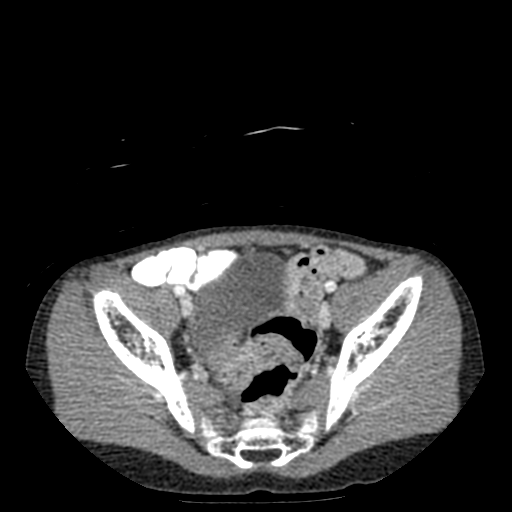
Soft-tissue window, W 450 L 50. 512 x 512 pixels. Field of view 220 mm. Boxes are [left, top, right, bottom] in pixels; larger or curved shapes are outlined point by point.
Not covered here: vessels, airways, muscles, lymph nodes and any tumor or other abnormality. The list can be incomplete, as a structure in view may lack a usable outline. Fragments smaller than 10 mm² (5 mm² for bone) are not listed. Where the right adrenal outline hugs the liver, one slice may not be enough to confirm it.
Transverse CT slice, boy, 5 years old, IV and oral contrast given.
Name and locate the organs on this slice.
- Small intestine: outline 182,246 192,248 199,255 221,249 233,250 237,255 226,268 197,291 193,291 182,284 165,283 151,287 133,279 131,268 134,264 165,250
- Large intestine: outline 317,243 361,255 367,271 359,279 343,281 331,278 322,284 319,304 321,345 291,393 287,406 272,415 245,416 232,405 214,372 213,363 240,334 287,309 290,287 285,261 292,253 305,251
- Urinary bladder: outline 256,256 271,258 281,266 285,278 286,301 278,311 240,328 229,341 215,345 202,330 196,308 198,297 240,259
- Skeleton: outline 102,290 117,293 135,316 165,340 173,370 193,419 192,432 178,422 170,411 165,396 129,369 108,345 94,309 94,296; outline 312,415 315,416 317,426 314,431 309,433 313,438 311,446 306,451 300,452 281,466 275,466 271,463 281,456 282,450 279,447 268,447 276,444 278,442 277,439 254,437 245,440 244,442 247,446 258,447 241,449 239,451 241,458 252,464 248,468 241,468 226,457 214,455 208,450 207,444 212,438 204,435 204,429 201,426 203,419 207,428 209,429 211,426 211,429 216,433 214,436 222,438 219,442 214,443 213,446 219,448 222,454 234,456 236,454 235,448 242,439 240,437 236,438 235,436 246,428 244,424 249,420 267,418 274,423 273,426 275,428 283,433 283,435 279,435 278,437 281,439 281,442 289,448 285,452 287,455 307,447 308,440 300,437 298,432 304,425 306,419 310,418; outline 416,276 421,278 421,290 408,328 379,365 355,386 339,417 326,429 332,377 340,363 344,339 400,283
- Outer skin contour: outline 261,223 338,230 420,248 438,257 461,285 473,310 482,350 479,377 456,414 428,444 396,469 367,483 315,494 242,496 189,495 142,484 109,465 84,445 60,420 36,386 28,367 27,348 40,303 63,272 87,258 189,230